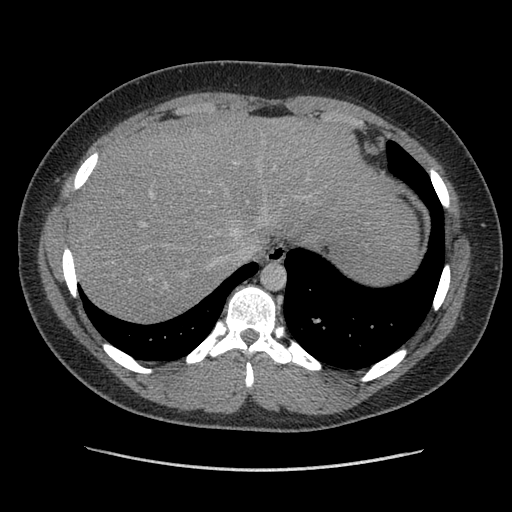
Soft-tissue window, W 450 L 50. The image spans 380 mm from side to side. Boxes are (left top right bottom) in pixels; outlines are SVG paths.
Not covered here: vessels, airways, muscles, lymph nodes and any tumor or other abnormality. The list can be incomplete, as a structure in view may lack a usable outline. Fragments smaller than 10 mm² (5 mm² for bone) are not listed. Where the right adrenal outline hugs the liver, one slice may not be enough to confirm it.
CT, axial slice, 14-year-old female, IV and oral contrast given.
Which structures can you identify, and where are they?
| Structure | Location |
|---|---|
| Liver | outline M201 114L299 117L351 130L363 159L415 216L419 253L413 272L390 285H367L349 277L313 247L289 237L272 235L243 265L193 305L172 317L138 324L99 307L80 283L72 251V229L83 188L101 163L132 135L169 121Z; 274.7 cm² |
| Right lung | outline M250 263H254L255 272L226 295L221 311L209 332L188 353L174 359H140L125 352L95 327L84 308V299H87L99 310L118 320L142 326L161 324L181 316L199 304L238 269Z; 27.7 cm² |
| Spinal canal | (242 329 257 343) |
| Esophagus | (260 242 286 264); 2.3 cm² |
| Left lung | outline M389 141L400 146L429 177L443 211V266L423 320L396 349L364 367H339L309 353L288 327L284 316L288 271L284 262L291 250H306L316 254L346 279L370 290L392 288L413 277L428 251L432 217L417 192L388 167L386 145Z with a hole M312 317H320L322 321L313 324Z; 77.5 cm² |
| Bones | (62 250 76 295); outline M95 153L97 155L96 164L87 177V179L79 187H75L74 180L78 170L81 165Z; outline M106 344L128 355L138 365L150 371L148 373H141L124 367L114 360L105 351L104 345Z; outline M248 287L263 291L273 302L274 326L270 336L287 350L296 343L319 363L318 369L310 370L291 360L280 363L264 351L251 352L248 348H232L214 356L210 353V348L200 361L192 363L187 361L188 355L214 331L218 322L224 326L225 331L223 334H218L212 344L214 346L228 334L226 318L230 301L237 292Z with a hole M248 327L259 333L258 339L248 348L239 335Z; (245 363 253 385); (275 327 282 337); outline M402 350L405 353L402 359L395 366L373 379L365 381L363 380L365 375L374 365L396 352Z; outline M431 170H433L441 178L446 187L449 197V203L446 206L441 202L434 188L431 179Z; outline M446 266L449 268V286L443 301L436 309L434 307V298L440 282L442 272Z |
| Skin surface | outline M215 60L331 66L377 76L428 104L452 128L470 153L497 212L503 248L501 279L487 325L475 348L457 371L432 392L398 409L318 431L274 433L268 430L190 427L132 413L99 396L58 360L42 338L26 304L18 271L20 208L42 158L77 117L118 86L170 66Z |